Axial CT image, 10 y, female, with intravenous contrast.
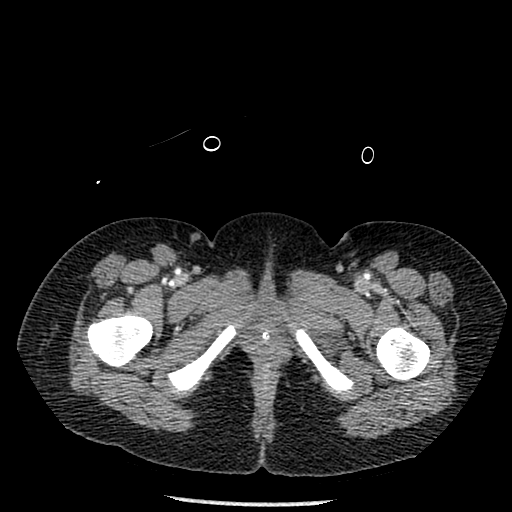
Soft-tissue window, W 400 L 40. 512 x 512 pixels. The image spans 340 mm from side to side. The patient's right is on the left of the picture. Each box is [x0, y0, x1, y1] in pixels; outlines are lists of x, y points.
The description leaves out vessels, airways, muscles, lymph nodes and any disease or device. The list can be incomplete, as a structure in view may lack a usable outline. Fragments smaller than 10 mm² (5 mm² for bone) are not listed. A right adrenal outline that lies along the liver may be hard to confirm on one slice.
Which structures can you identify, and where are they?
| Label | Position |
|---|---|
| Rectum | [260, 360, 272, 380] |
| Upper right femur | [89, 316, 152, 366] |
| Upper left femur | [377, 329, 429, 379] |
| Remaining bones | outline 229,326 233,326 235,334 209,363 197,382 187,389 178,389 172,383 169,374 183,368 200,357 219,335; outline 298,330 303,330 321,355 333,367 352,382 349,388 345,390 337,390 332,388 328,384 316,365 298,342 296,338 296,332 |
| Body surface (skin) | outline 256,212 280,213 302,220 329,242 367,222 395,221 428,226 466,248 496,283 505,308 485,368 451,420 414,455 376,469 334,477 292,477 265,471 244,474 186,471 150,463 116,447 81,437 61,421 44,399 22,359 18,334 36,290 70,247 94,230 128,218 169,218 186,222 209,234 235,218 |